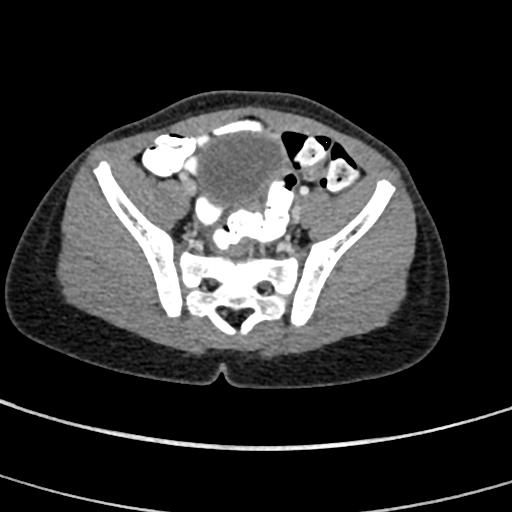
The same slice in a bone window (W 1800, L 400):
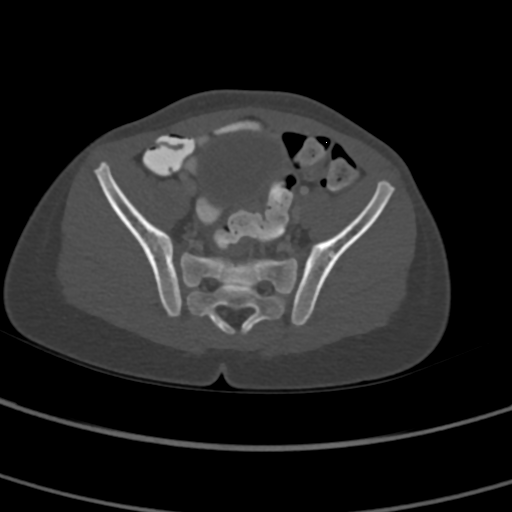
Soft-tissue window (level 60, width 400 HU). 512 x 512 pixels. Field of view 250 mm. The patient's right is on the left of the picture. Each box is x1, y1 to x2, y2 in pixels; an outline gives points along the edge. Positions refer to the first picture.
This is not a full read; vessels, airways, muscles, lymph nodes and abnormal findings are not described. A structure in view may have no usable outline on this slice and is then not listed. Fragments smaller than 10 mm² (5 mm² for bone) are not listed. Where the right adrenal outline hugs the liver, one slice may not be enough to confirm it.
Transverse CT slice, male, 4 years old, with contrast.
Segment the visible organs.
Small intestine at outline [241, 120, 256, 120, 261, 122, 263, 127, 259, 133, 247, 131, 229, 132, 217, 135, 206, 141, 199, 152, 197, 177, 187, 169, 172, 175, 160, 176, 149, 170, 142, 162, 142, 156, 146, 148, 156, 138, 165, 133, 172, 132, 183, 136, 195, 137]; outline [202, 192, 204, 192, 209, 198, 220, 204, 229, 204, 222, 214, 213, 223, 207, 225, 203, 224, 200, 221, 196, 213, 196, 201]. Urinary bladder: outline [231, 134, 255, 134, 274, 140, 281, 149, 281, 162, 270, 180, 256, 193, 234, 201, 219, 201, 209, 195, 202, 186, 200, 157, 203, 148, 210, 141]. Large intestine at outline [281, 130, 331, 137, 353, 157, 360, 170, 359, 177, 339, 191, 322, 189, 315, 181, 301, 181, 295, 191, 288, 228, 281, 237, 270, 242, 254, 241, 232, 257, 215, 252, 208, 244, 212, 229, 235, 203, 261, 192, 278, 173, 284, 158, 278, 136]. The bones are at outline [102, 161, 108, 164, 113, 178, 126, 197, 149, 222, 164, 231, 171, 239, 172, 260, 182, 302, 177, 316, 169, 316, 163, 307, 152, 269, 141, 246, 116, 215, 102, 191, 94, 173]; outline [184, 252, 196, 256, 219, 257, 235, 265, 261, 259, 294, 258, 297, 274, 288, 294, 277, 292, 267, 279, 258, 281, 252, 287, 262, 297, 278, 296, 283, 299, 283, 312, 278, 318, 259, 321, 244, 334, 241, 326, 255, 312, 252, 307, 220, 304, 214, 308, 216, 314, 235, 331, 232, 334, 222, 331, 207, 315, 193, 314, 186, 302, 187, 296, 194, 290, 206, 295, 212, 294, 222, 283, 214, 277, 202, 277, 195, 287, 188, 287, 182, 279, 180, 266]; outline [380, 180, 386, 180, 395, 189, 385, 207, 372, 225, 339, 257, 323, 283, 310, 316, 302, 325, 297, 326, 291, 320, 293, 300, 312, 246, 335, 235, 345, 227, 370, 200]. The skin surface is at outline [215, 90, 285, 92, 309, 98, 368, 132, 402, 160, 435, 222, 449, 274, 447, 321, 438, 342, 424, 358, 385, 377, 311, 390, 251, 390, 226, 383, 178, 385, 101, 371, 72, 361, 29, 339, 13, 324, 1, 302, 1, 283, 24, 227, 61, 172, 86, 147, 106, 133, 188, 96].